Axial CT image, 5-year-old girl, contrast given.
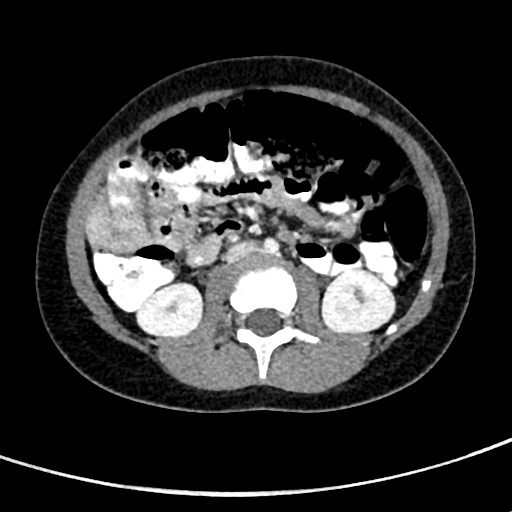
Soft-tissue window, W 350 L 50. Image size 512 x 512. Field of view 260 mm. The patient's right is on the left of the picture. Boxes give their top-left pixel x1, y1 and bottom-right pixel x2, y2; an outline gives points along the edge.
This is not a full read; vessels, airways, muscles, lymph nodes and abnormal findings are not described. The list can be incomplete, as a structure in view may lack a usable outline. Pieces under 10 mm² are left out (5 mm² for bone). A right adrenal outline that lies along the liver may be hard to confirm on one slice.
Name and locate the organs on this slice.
Spinal canal: outline [261, 308, 275, 310, 279, 314, 281, 319, 279, 328, 273, 333, 266, 336, 259, 336, 253, 333, 248, 325, 248, 319, 250, 314, 253, 311]. Small intestine: outline [125, 153, 153, 178, 186, 189, 219, 186, 253, 173, 278, 176, 299, 170, 308, 180, 313, 180, 323, 172, 340, 175, 367, 172, 381, 194, 379, 210, 398, 265, 397, 284, 392, 287, 377, 273, 359, 264, 349, 265, 330, 276, 314, 271, 275, 236, 286, 229, 307, 232, 306, 226, 292, 215, 250, 200, 211, 204, 201, 210, 195, 230, 197, 236, 203, 236, 217, 222, 228, 218, 243, 220, 245, 227, 240, 233, 229, 233, 217, 258, 200, 268, 187, 268, 178, 250, 158, 240, 146, 241, 125, 253, 92, 247, 85, 234, 88, 205, 103, 175]. The large intestine is at outline [151, 243, 162, 244, 176, 251, 182, 258, 182, 272, 175, 279, 151, 289, 141, 299, 136, 311, 129, 313, 118, 307, 108, 297, 103, 284, 94, 273, 92, 255, 94, 250, 98, 249, 124, 256]; outline [261, 88, 295, 92, 346, 108, 372, 120, 392, 137, 399, 149, 401, 171, 410, 183, 421, 189, 427, 210, 425, 245, 413, 264, 403, 262, 396, 251, 382, 212, 385, 196, 374, 176, 366, 170, 339, 172, 323, 169, 309, 177, 298, 167, 273, 174, 245, 172, 215, 184, 184, 186, 157, 177, 137, 159, 135, 146, 139, 136, 160, 121, 191, 106]. The right kidney is at outline [179, 282, 187, 282, 193, 285, 201, 295, 202, 312, 197, 326, 190, 333, 180, 336, 156, 336, 143, 330, 137, 324, 136, 316, 144, 300, 157, 290]. Left kidney: outline [351, 268, 361, 268, 379, 278, 387, 285, 395, 298, 395, 309, 391, 317, 370, 331, 335, 331, 327, 326, 322, 317, 321, 308, 326, 288, 340, 273]. Bones at outline [271, 268, 279, 268, 285, 271, 293, 282, 295, 301, 291, 309, 288, 312, 283, 312, 272, 307, 259, 307, 247, 312, 237, 310, 231, 302, 231, 297, 241, 278, 249, 273]; outline [284, 328, 291, 328, 307, 334, 311, 336, 313, 340, 308, 341, 299, 337, 293, 337, 288, 341, 276, 346, 270, 354, 265, 373, 262, 375, 258, 366, 258, 359, 255, 350, 249, 344, 240, 340, 238, 334, 241, 330, 248, 330, 258, 336, 267, 337]. Skin surface at outline [253, 55, 318, 58, 345, 66, 378, 84, 402, 103, 439, 142, 457, 168, 469, 195, 475, 229, 475, 274, 461, 324, 446, 351, 429, 371, 407, 387, 381, 399, 322, 412, 255, 410, 205, 413, 157, 407, 116, 395, 85, 378, 59, 352, 42, 320, 35, 288, 38, 232, 48, 199, 71, 161, 122, 105, 155, 81, 201, 62].